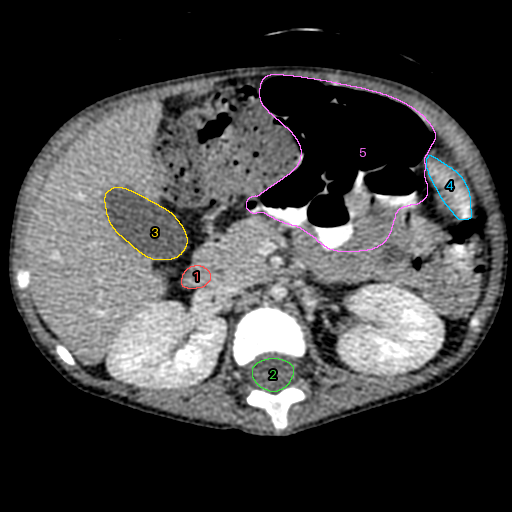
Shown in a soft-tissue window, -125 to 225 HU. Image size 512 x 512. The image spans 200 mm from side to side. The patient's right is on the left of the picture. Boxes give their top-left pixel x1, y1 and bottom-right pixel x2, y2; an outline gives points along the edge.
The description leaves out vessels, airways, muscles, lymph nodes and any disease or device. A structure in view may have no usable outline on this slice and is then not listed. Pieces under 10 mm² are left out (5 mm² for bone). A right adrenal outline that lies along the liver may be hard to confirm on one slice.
CT, axial slice, 3 y, girl, with intravenous and oral contrast.
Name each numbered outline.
1: duodenum
2: spinal canal
3: gallbladder
4: spleen
5: small intestine
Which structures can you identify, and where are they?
Spinal canal: outline [268, 358, 282, 359, 289, 362, 293, 366, 293, 375, 289, 383, 285, 387, 277, 391, 269, 391, 260, 387, 252, 377, 252, 367, 257, 362]
Liver: outline [149, 101, 157, 102, 160, 107, 152, 146, 157, 195, 150, 196, 115, 183, 102, 191, 101, 203, 114, 234, 159, 272, 164, 289, 157, 297, 131, 309, 99, 360, 87, 364, 61, 340, 34, 299, 26, 254, 32, 214, 50, 172, 80, 137, 107, 117]; about 33.4 cm² on this slice
Gallbladder: outline [113, 187, 131, 190, 171, 212, 182, 225, 187, 237, 186, 246, 181, 254, 171, 259, 152, 259, 139, 252, 119, 235, 108, 220, 104, 202, 105, 193]; about 6.0 cm² on this slice
Spleen: outline [428, 155, 437, 158, 451, 167, 462, 177, 468, 188, 470, 196, 470, 218, 458, 219, 444, 203, 426, 168, 426, 158]; about 2.5 cm² on this slice
Pancreas: outline [248, 218, 262, 218, 272, 222, 281, 235, 271, 244, 261, 269, 250, 281, 234, 289, 217, 290, 212, 285, 211, 271, 198, 259, 197, 252, 203, 246, 218, 241, 231, 227]; about 5.7 cm² on this slice
Duodenum: x1=181 y1=265 x2=210 y2=288
Small intestine: outline [270, 74, 314, 78, 380, 92, 411, 106, 432, 126, 435, 139, 424, 158, 427, 195, 419, 203, 397, 211, 391, 231, 382, 244, 359, 251, 329, 249, 295, 225, 263, 212, 252, 213, 246, 208, 249, 197, 258, 195, 288, 174, 297, 165, 301, 154, 292, 133, 260, 101, 260, 83]; about 34.1 cm² on this slice
Large intestine: outline [246, 82, 251, 87, 254, 102, 289, 139, 294, 151, 293, 163, 272, 181, 230, 203, 189, 206, 169, 200, 162, 191, 157, 171, 158, 142, 166, 118, 177, 106, 194, 96]; outline [411, 211, 424, 212, 449, 226, 474, 223, 484, 234, 487, 274, 479, 301, 468, 318, 455, 318, 444, 313, 412, 287, 389, 280, 382, 273, 380, 264, 384, 249, 398, 220]; about 31.4 cm² on this slice
Right kidney: outline [166, 300, 181, 303, 192, 316, 217, 317, 225, 321, 225, 336, 211, 371, 200, 382, 177, 389, 143, 388, 111, 376, 106, 367, 106, 353, 119, 329, 142, 306]; about 12.4 cm² on this slice
Left kidney: outline [371, 283, 405, 288, 426, 301, 441, 318, 444, 326, 441, 346, 429, 361, 417, 369, 387, 376, 368, 375, 350, 369, 338, 359, 335, 344, 347, 319, 348, 298, 357, 288]; about 12.0 cm² on this slice
Skeleton: x1=18 y1=272 x2=28 y2=287; x1=57 y1=346 x2=73 y2=363; outline [266, 307, 277, 309, 295, 320, 302, 333, 301, 338, 305, 345, 303, 353, 293, 355, 276, 350, 263, 351, 255, 355, 253, 359, 239, 364, 233, 349, 237, 327, 247, 314]; outline [288, 388, 295, 388, 300, 390, 304, 396, 300, 400, 292, 402, 288, 406, 285, 415, 286, 424, 284, 427, 281, 428, 277, 428, 275, 426, 272, 420, 272, 416, 264, 407, 252, 405, 247, 401, 247, 398, 254, 390, 263, 391, 271, 395, 277, 395]; x1=471 y1=318 x2=478 y2=326
Outer skin contour: outline [278, 66, 345, 72, 410, 88, 440, 106, 471, 137, 491, 173, 508, 220, 507, 289, 481, 345, 454, 375, 428, 391, 289, 435, 254, 435, 192, 425, 145, 413, 79, 389, 38, 350, 22, 322, 10, 287, 8, 246, 12, 218, 20, 187, 32, 161, 69, 118, 107, 96, 202, 72]